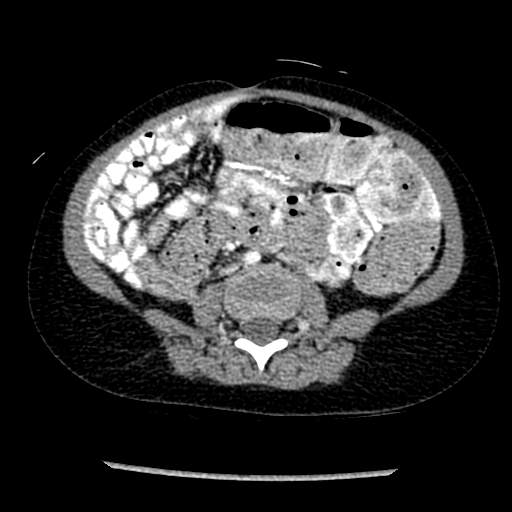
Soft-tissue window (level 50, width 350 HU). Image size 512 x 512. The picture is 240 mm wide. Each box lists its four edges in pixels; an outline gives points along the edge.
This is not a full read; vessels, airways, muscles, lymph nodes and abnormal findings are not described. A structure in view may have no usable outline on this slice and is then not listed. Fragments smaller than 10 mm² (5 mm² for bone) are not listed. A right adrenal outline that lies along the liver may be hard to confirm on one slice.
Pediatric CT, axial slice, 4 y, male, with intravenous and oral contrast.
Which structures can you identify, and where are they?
The small intestine is at outline (250, 91) (254, 93) (234, 99) (222, 108) (217, 144) (212, 144) (208, 137) (201, 137) (185, 154) (153, 175) (152, 179) (160, 186) (159, 197) (138, 215) (141, 234) (149, 249) (136, 263) (143, 291) (95, 259) (86, 245) (84, 210) (90, 190) (105, 167) (130, 142) (160, 122) (218, 98); outline (225, 159) (276, 169) (305, 184) (330, 184) (349, 188) (351, 191) (326, 189) (319, 200) (327, 209) (311, 203) (302, 193) (286, 191) (281, 197) (279, 214) (275, 222) (273, 212) (256, 202) (249, 187) (235, 183) (225, 189) (221, 201) (236, 207) (239, 211) (237, 214) (212, 204) (183, 221) (174, 223) (173, 216) (164, 206) (189, 186) (198, 186) (208, 192) (215, 192) (217, 169). Large intestine at outline (263, 94) (285, 96) (367, 122) (419, 166) (437, 203) (439, 234) (431, 262) (405, 293) (376, 295) (359, 289) (355, 285) (357, 260) (342, 283) (326, 285) (308, 274) (306, 270) (309, 267) (293, 267) (273, 252) (257, 251) (238, 238) (227, 239) (220, 245) (189, 295) (164, 299) (145, 289) (139, 275) (140, 262) (160, 252) (191, 218) (199, 218) (208, 210) (236, 217) (240, 215) (237, 203) (224, 200) (235, 186) (246, 188) (251, 203) (269, 213) (269, 224) (273, 228) (282, 218) (284, 198) (288, 194) (298, 194) (309, 206) (323, 210) (332, 224) (333, 212) (322, 197) (329, 192) (355, 193) (346, 184) (306, 181) (275, 166) (232, 159) (224, 153) (221, 147) (224, 111) (235, 102) with a hole (395, 219) (401, 220) (386, 226) (371, 239) (379, 224) with a hole (330, 226) (331, 252) (322, 264) (312, 268) (329, 248); outline (161, 212) (166, 213) (169, 216) (168, 228) (162, 243) (158, 247) (152, 247) (148, 239) (150, 224) (153, 218). The bones are at outline (240, 338) (246, 339) (258, 346) (265, 346) (278, 339) (286, 340) (287, 344) (283, 348) (273, 352) (266, 360) (262, 369) (260, 369) (256, 360) (248, 351) (236, 346) (235, 342). The skin surface is at outline (281, 75) (318, 78) (380, 99) (428, 132) (458, 164) (485, 215) (499, 273) (497, 320) (484, 353) (466, 375) (442, 393) (395, 413) (366, 417) (296, 419) (162, 405) (112, 395) (86, 383) (66, 368) (47, 347) (34, 324) (28, 302) (30, 251) (42, 209) (54, 184) (70, 162) (96, 137) (161, 91) (199, 80) (220, 80) (247, 86).